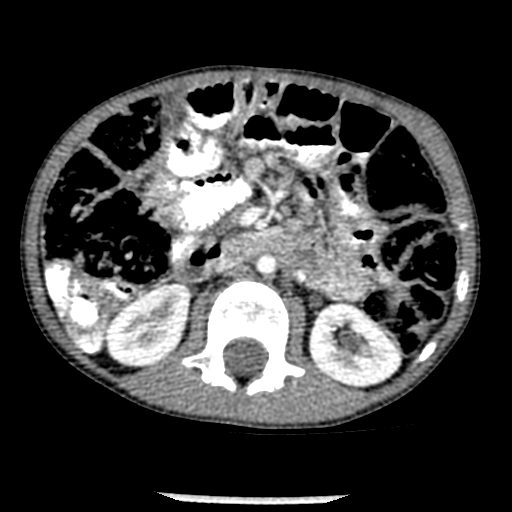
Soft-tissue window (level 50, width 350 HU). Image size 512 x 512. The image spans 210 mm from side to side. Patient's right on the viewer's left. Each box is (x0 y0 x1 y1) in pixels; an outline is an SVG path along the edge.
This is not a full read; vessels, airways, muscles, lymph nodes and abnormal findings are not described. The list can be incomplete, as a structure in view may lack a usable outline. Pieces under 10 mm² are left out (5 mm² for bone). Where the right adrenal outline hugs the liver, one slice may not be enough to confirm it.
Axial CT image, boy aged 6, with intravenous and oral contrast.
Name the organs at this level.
Large intestine, right kidney, small intestine, duodenum, spinal canal and left kidney.
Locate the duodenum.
Outline M284 232L293 233L298 241L297 253L289 261H282L268 253L242 258H227L214 266L206 280L196 284L182 282L174 274L176 262L182 253L201 240L219 238L243 240Z.
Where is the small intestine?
Outline M252 75L314 86L356 98L381 108L393 118L388 130L367 156L361 171L359 192L379 231L380 279L356 300L337 299L315 291L305 286L292 271L289 264L299 253L302 238L292 226L291 200L268 182L225 214L212 231L192 240L175 259L173 257V223L154 201L146 177L153 170L168 130L178 115L177 95L195 84Z.
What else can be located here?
Large intestine: outline M153 94L167 95L176 111L144 177L151 202L172 229L169 268L161 280L128 299L112 314L105 331L104 351L90 355L70 339L50 300L40 253L42 209L54 176L80 140L119 107Z; outline M398 123L406 125L416 137L445 186L450 220L459 247L458 272L447 309L423 346L411 355L366 312L361 303L384 276L380 252L383 232L366 203L362 177L374 149Z
Right kidney: outline M167 284H180L189 289L188 312L179 343L166 357L150 365L131 366L116 361L108 353L106 346V335L112 320L144 294Z
Spinal canal: outline M241 338L254 339L259 342L266 350L265 363L260 370L250 375H245L233 371L228 366L225 359V352L228 346L233 341Z
Left kidney: outline M336 303L357 307L397 348L401 361L384 380L367 386L343 383L322 371L313 360L309 348L313 323L325 307Z
Skeleton: outline M240 281L266 286L280 298L288 319L284 359L304 371L300 376L287 374L282 386L272 391L247 392L249 385L263 375L269 359L265 346L254 337H235L222 350L223 372L235 385L233 390L206 383L201 377L200 367H188L182 363L185 358L205 349L209 316L217 297Z; (419 343 435 360); (457 271 467 300)
Outer skin contour: outline M226 65L341 78L408 102L427 113L443 129L467 178L477 211L481 249L479 288L469 321L449 352L418 385L389 405L355 421L319 429L276 430L207 424L156 413L100 385L66 361L46 339L28 305L20 269L22 216L34 178L60 136L79 118L126 90L175 72Z